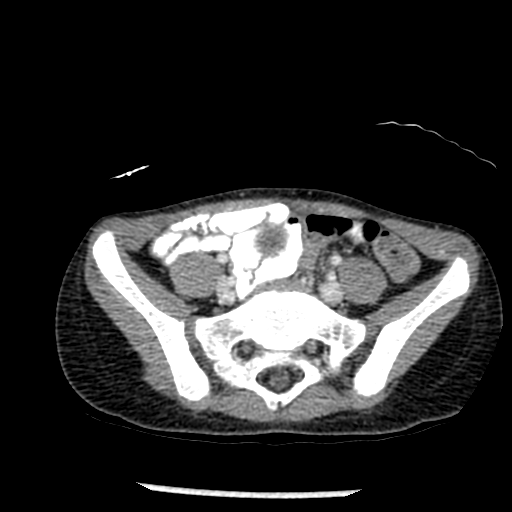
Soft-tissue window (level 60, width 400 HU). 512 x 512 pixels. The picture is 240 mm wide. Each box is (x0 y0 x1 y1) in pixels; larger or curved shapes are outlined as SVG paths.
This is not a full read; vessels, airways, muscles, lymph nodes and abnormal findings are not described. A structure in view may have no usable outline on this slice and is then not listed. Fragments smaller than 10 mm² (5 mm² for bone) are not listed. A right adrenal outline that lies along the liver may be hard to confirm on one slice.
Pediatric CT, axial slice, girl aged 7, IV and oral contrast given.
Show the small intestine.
Outline M273 203L289 206L297 222L301 251L295 271L262 283L242 299L236 295V281L229 270V256L225 251H189L176 257L169 267L150 252L152 242L163 230L186 218Z; 17.7 cm².
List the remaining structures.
Large intestine: outline M303 212L329 213L350 217L355 220V225L351 230L338 237L324 241L318 247L311 266L306 269H303L298 265L304 249L299 220V216Z; outline M365 217L371 218L392 230L418 253L421 258V267L415 275L407 277L399 283L386 272L380 264L373 248L362 234L361 229Z; 8.5 cm²
Urinary bladder: outline M266 223L279 224L283 226L290 235L287 247L279 254L270 257L259 254L254 249L252 244V237L256 228Z; 2.3 cm²
Bones: outline M107 231L111 232L119 258L139 290L160 311L183 322L188 349L208 381L207 394L198 400L188 399L178 392L170 365L152 327L107 280L98 267L93 256V246L100 235Z; outline M271 290L303 292L365 327L362 341L336 368L306 386L287 403L279 400L274 409L252 389L233 385L221 376L214 368L217 361L206 354L195 334L196 320L227 313L256 294Z with a hole M241 339H252L258 346L257 351L244 362L234 356L233 346Z with a hole M307 339H319L330 347L327 366L316 368L302 360L296 362L305 376L284 394L270 392L255 381L256 374L264 367L291 361L292 352Z; outline M458 257L467 265L469 278L467 290L433 311L415 328L398 352L381 389L367 396L358 393L354 388V378L372 352L383 327L404 316L422 302Z
Skin surface: outline M250 187L309 188L334 192L387 211L454 226L479 244L499 288L501 322L482 373L454 413L438 421L381 435L214 436L145 429L93 408L77 394L60 364L55 339V312L62 279L87 231L111 214L156 208Z